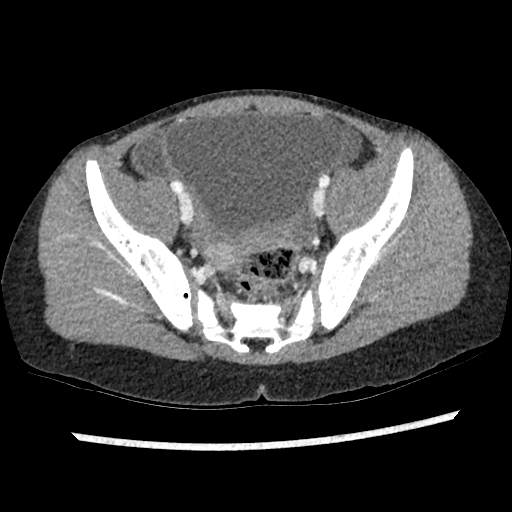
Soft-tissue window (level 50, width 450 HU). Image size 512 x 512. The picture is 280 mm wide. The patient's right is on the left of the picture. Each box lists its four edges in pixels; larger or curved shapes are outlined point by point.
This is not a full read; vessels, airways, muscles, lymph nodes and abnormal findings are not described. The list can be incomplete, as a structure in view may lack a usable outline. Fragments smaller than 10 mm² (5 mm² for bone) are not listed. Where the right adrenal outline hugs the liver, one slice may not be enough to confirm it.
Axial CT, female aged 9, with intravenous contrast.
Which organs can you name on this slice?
Small bowel, bladder, gonad and large bowel.
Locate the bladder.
Outline (249, 110) (330, 114) (356, 128) (363, 141) (353, 160) (334, 165) (321, 174) (307, 207) (299, 216) (250, 235) (226, 238) (212, 231) (200, 219) (186, 185) (168, 163) (163, 138) (166, 128) (180, 118); area 53.1 cm².
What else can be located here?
Small bowel: outline (160, 127) (163, 127) (163, 154) (173, 174) (173, 177) (168, 180) (151, 179) (146, 177) (135, 168) (130, 158) (133, 145) (144, 135); area 4.5 cm²
Gonad: outline (205, 239) (222, 240) (230, 243) (234, 247) (237, 257) (237, 268) (232, 275) (227, 276) (223, 274) (200, 255) (199, 247); area 3.1 cm²
Large bowel: outline (276, 240) (292, 242) (300, 249) (297, 266) (292, 277) (281, 290) (274, 293) (259, 296) (244, 294) (235, 280) (240, 268) (240, 249) (247, 245); area 8.7 cm²
Bone: outline (88, 160) (96, 161) (106, 191) (124, 220) (137, 232) (162, 242) (181, 264) (191, 294) (192, 323) (186, 329) (180, 329) (166, 317) (143, 282) (102, 231) (89, 197) (85, 171); outline (199, 290) (212, 301) (217, 324) (223, 329) (233, 328) (236, 323) (237, 319) (230, 307) (233, 302) (278, 305) (280, 311) (277, 320) (289, 328) (294, 323) (302, 299) (310, 290) (314, 306) (311, 331) (306, 338) (288, 343) (272, 353) (266, 351) (266, 348) (274, 341) (271, 337) (243, 336) (240, 342) (248, 350) (238, 352) (227, 343) (210, 340) (205, 336) (204, 327) (197, 317); outline (406, 148) (411, 150) (413, 156) (412, 187) (406, 212) (380, 248) (379, 258) (365, 273) (344, 316) (333, 327) (327, 328) (320, 320) (321, 302) (317, 292) (324, 265) (342, 236) (361, 227) (375, 215) (388, 193) (399, 157)
Body surface (skin): outline (242, 89) (288, 90) (330, 99) (415, 128) (437, 144) (476, 186) (510, 239) (510, 292) (495, 336) (486, 344) (405, 381) (304, 402) (252, 401) (231, 406) (176, 406) (121, 395) (41, 371) (29, 364) (18, 348) (1, 298) (1, 264) (22, 217) (55, 168) (73, 148) (94, 136) (193, 97)